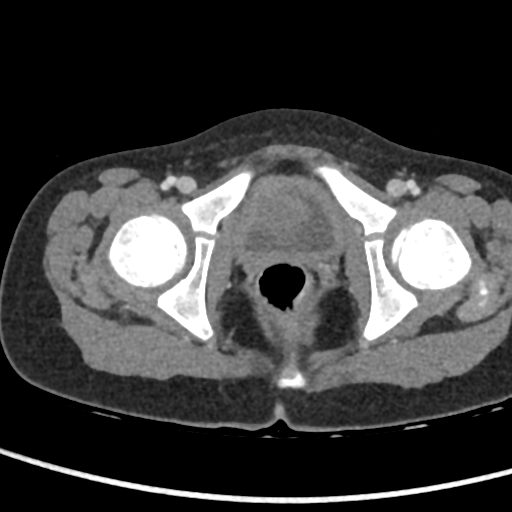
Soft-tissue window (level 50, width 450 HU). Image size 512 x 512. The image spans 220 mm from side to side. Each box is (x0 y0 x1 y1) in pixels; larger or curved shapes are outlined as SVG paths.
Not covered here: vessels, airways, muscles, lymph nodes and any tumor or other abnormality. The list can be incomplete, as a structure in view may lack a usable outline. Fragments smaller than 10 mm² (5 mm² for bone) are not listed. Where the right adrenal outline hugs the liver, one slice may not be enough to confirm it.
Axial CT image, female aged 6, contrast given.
Structures:
- Head of the right femur: outline M147 215L162 216L172 222L183 237L186 253L182 266L167 280L157 285L140 286L130 283L116 271L110 260V248L116 234L125 223Z
- Bladder: outline M274 176L308 179L325 191L337 212L342 230L341 245L334 255L252 260L238 252L237 227L250 192L259 180Z
- Rectum: outline M279 259L300 263L308 270L313 280L304 331L293 347H288L284 343L255 292V281L259 271L269 262Z
- Uterus with cervix: (255 259 272 269)
- Upper left femur: outline M420 220L442 222L461 242L470 264L467 272L455 283L432 288L415 285L407 280L398 265L392 262L391 250L397 236L404 228H409Z; (479 282 488 305)
- Remaining bones: outline M197 237L214 241L204 288L205 310L212 331V334L206 339L197 336L184 327L157 304L158 298L163 293L184 279L190 272L194 264L195 239Z; outline M241 173H248L250 175L244 194L237 205L217 222L215 233L210 234L205 231H195L190 219L183 212L182 206L217 188Z; (281 374 303 386); outline M322 167L337 170L362 191L395 210V215L382 232H373L366 235L363 224L352 217L338 201L326 179L318 170Z; outline M377 239L383 241L382 257L385 267L396 282L415 297L417 305L395 325L369 340L364 336V330L371 307V282L364 246L365 242Z
- Body surface (skin): outline M272 108L334 114L412 148L510 171V401L416 427L338 434L285 428H200L98 412L29 383L1 356V259L25 209L44 184L65 168L89 158L172 142L235 116Z